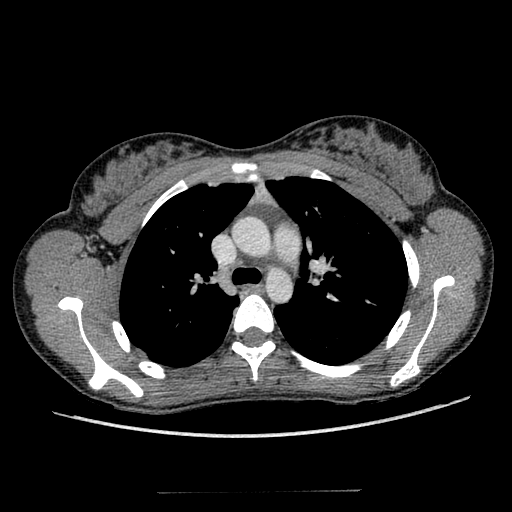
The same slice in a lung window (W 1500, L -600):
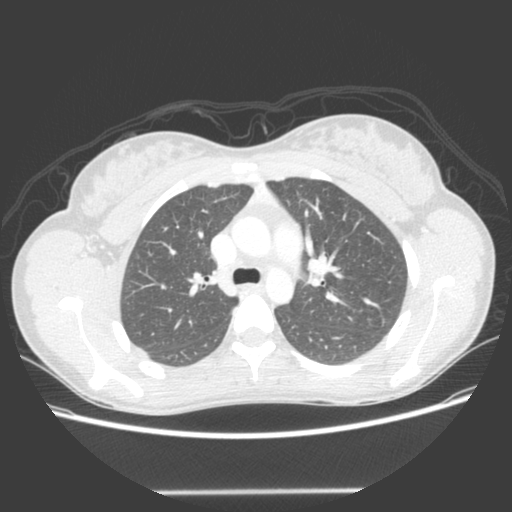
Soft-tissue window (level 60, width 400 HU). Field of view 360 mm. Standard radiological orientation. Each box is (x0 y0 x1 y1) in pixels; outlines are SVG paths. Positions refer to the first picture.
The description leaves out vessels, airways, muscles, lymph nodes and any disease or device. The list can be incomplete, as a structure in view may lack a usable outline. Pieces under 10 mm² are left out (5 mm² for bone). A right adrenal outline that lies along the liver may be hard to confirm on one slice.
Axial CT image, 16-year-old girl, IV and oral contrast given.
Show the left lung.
Outline M294 177L330 182L360 202L389 230L403 254L407 277L397 317L375 345L347 361L327 363L305 355L288 341L276 319L275 310L291 300L298 283L316 287L328 274L341 276L333 264L334 256L323 251L315 252L310 234L303 231L268 185L272 181Z with a hole M328 291L333 292L339 301L328 300L325 297Z.
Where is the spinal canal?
At (243 327 263 346).
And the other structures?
- Right breast: outline M155 133L182 134L207 141L229 159L202 157L172 165L141 184L100 221H80L70 208L72 191L79 174L114 146Z
- Right lung: outline M241 184L248 186L251 194L211 238L209 256L214 264L212 270L206 275L195 271L187 280L191 296L208 286H215L226 296L237 300L230 311L223 337L213 350L191 363L172 365L158 361L131 340L122 321V290L132 251L151 218L175 196L197 186L217 188Z
- Esophagus: (246 286 260 292)
- Left breast: outline M346 115L369 117L391 124L424 149L435 166L441 190L439 203L431 212L415 214L393 188L358 167L316 153L268 144L313 122Z
- Bones: outline M65 297H77L82 301V308L80 312L81 326L86 339L98 355L110 367L130 378L140 387L142 394L139 397L133 394L124 383L113 377L108 378L105 383L98 389L90 385L89 381L93 376L95 370L93 357L81 337L76 314L70 309L63 310L58 306V303Z; outline M114 322L120 324L125 332L129 343L128 351H125L121 347L115 337L112 327V324Z; (139 361 163 378); outline M181 180L186 185V188L172 195L164 201L143 224V220L153 204L166 191Z; (232 163 256 172); outline M267 341H271L275 345V347L260 362L257 367V378L254 379L250 365L245 358L232 349V345L234 342H239L246 347H259Z; (234 294 273 332); (250 174 256 179); outline M296 354L313 362L327 366L354 365L357 367V369L349 375L342 377L322 376V374L308 369Z; (311 170 329 179); outline M407 311L409 312L410 316L403 333L391 347H386L388 336L392 328L400 316Z; outline M446 275H450L454 279V283L451 286L443 287L438 293L436 315L433 325L417 355L416 363L419 367V371L415 375H413L406 383L392 385L390 382L392 378L391 377L407 363L415 347L420 342L430 323L434 309L433 284L438 278Z; outline M404 242H407L413 250L418 262L419 277L415 285L413 284L408 271L406 256L403 249Z
- Skin surface: outline M343 115L383 120L413 137L433 160L444 185L475 213L491 241L493 279L481 326L466 348L422 385L399 397L372 403L340 405L325 401H252L150 415L116 409L80 395L32 349L14 310L12 280L16 261L35 230L65 207L77 178L96 157L125 140L158 132L188 134L222 146L248 148L270 142L310 122Z